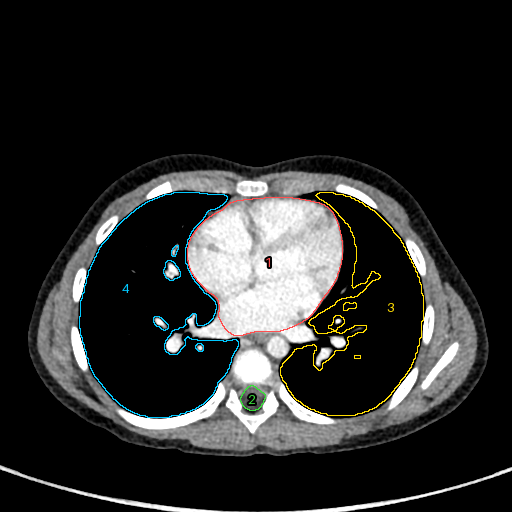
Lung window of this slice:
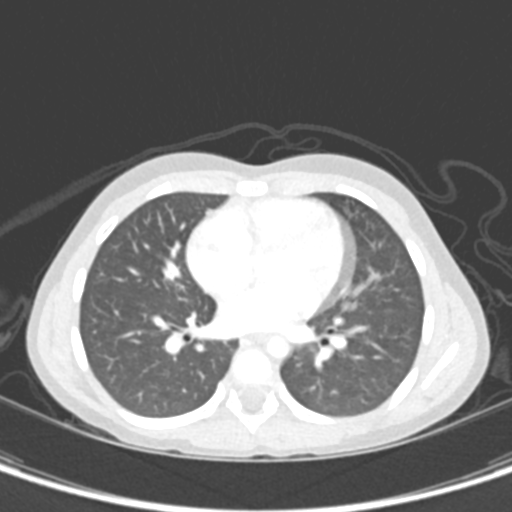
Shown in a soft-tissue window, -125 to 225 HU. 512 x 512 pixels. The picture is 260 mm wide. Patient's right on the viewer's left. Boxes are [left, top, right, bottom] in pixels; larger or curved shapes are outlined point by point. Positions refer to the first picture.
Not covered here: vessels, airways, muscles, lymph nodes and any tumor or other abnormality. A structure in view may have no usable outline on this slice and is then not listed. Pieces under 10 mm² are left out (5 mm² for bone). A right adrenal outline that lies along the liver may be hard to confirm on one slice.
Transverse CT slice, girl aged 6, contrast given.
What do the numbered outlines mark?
1: heart
2: spinal canal
3: left lung
4: right lung
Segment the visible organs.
Spinal canal: [240, 385, 265, 410]
Right lung: outline 173,192 224,194 227,199 206,213 191,232 185,248 185,262 192,277 215,301 213,318 204,325 197,325 193,313 183,327 171,332 164,348 170,354 176,354 187,336 198,340 236,339 238,346 227,372 203,404 179,415 147,417 120,405 94,376 80,335 80,300 94,257 116,226 145,202 with a hole 168,260 180,272 172,280 163,272 with a hole 155,316 168,327 164,330 157,326 153,321
Left lung: outline 319,192 350,196 374,210 403,243 419,277 423,295 421,337 411,367 384,401 355,415 327,415 308,408 293,397 280,375 282,363 294,349 314,344 313,364 319,370 335,350 346,347 348,336 362,332 365,325 355,325 342,333 317,333 308,322 337,300 356,296 380,276 372,271 365,283 352,287 356,260 354,238 348,225 315,195 with a hole 336,315 344,322 334,330 328,326
Heart: outline 264,197 292,197 327,206 333,212 341,234 341,264 331,288 313,313 302,322 280,331 233,335 218,317 217,299 190,271 188,242 205,219 230,202
Esophagus: [250, 333, 271, 344]
Bones: outline 73,327 77,329 79,334 79,338 85,355 85,369 83,369 78,364 74,355 71,342 71,331; [73, 269, 85, 301]; [96, 216, 117, 243]; outline 219,384 223,386 225,392 215,409 209,415 182,426 163,429 144,428 129,422 119,412 121,410 135,416 151,419 165,419 181,416 200,408 209,401 216,393; [147, 182, 171, 198]; outline 231,390 235,392 241,405 240,411 248,416 255,416 262,414 264,412 263,405 268,394 271,392 273,393 278,404 275,411 267,417 253,432 251,432 226,405; [234, 350, 270, 382]; [236, 181, 266, 195]; outline 281,385 283,385 287,393 298,404 312,412 329,418 332,420 332,422 316,423 299,418 294,414 289,406 281,398 279,393 279,387; outline 340,184 358,190 365,194 373,201 376,206 373,207 353,195 338,191 336,188; outline 415,368 417,369 417,375 411,388 406,395 395,406 391,408 390,403 394,393 406,377; [406, 240, 425, 275]; outline 454,343 457,343 458,345 455,355 437,373 429,385 423,388 422,383 426,377 447,349; [423, 306, 434, 343]
Skin surface: outline 174,154 205,154 250,165 309,155 340,156 373,166 401,184 427,216 473,292 483,316 487,359 479,380 466,398 448,414 422,429 369,449 331,456 238,459 197,457 177,451 136,447 89,423 63,405 41,380 28,348 30,318 42,282 86,211 108,186 146,162